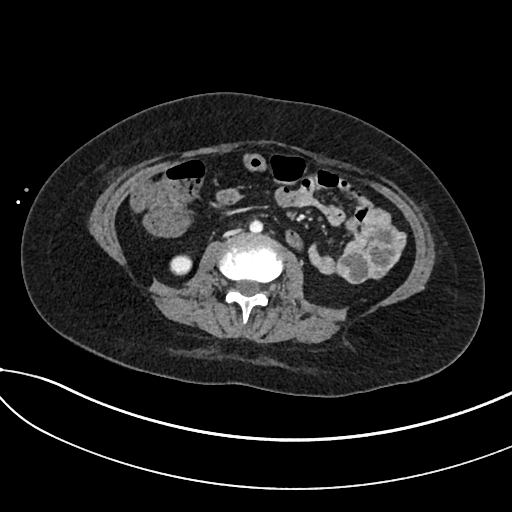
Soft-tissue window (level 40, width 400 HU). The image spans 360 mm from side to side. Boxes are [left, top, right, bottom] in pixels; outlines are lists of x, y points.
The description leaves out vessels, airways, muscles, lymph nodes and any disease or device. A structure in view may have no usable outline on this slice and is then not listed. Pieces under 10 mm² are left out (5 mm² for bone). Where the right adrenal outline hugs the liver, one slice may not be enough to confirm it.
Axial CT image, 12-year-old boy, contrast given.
On this slice:
Small intestine: [216, 188, 244, 206]; outline 249,153 258,154 266,161 268,155 274,153 299,156 307,163 306,175 327,169 344,177 373,203 389,212 393,225 407,234 398,261 382,278 370,278 356,285 337,274 324,275 308,259 311,244 315,242 320,254 335,260 354,235 346,230 343,223 332,226 314,206 277,205 275,194 279,185 270,172 252,171 246,167 243,155 with a hole 330,187 337,187 356,197 358,205 351,217 348,218 341,208 324,206 314,198 315,190
Large intestine: outline 195,157 203,162 206,170 199,195 188,205 193,215 190,228 182,235 173,238 150,235 143,225 147,211 144,209 135,213 132,210 132,191 142,180; [285, 228, 303, 253]
Right kidney: [169, 254, 192, 277]
Bones: [221, 248, 281, 281]; outline 230,292 238,292 246,297 251,297 256,294 262,294 267,299 267,302 264,305 254,305 250,309 247,316 247,321 245,322 243,320 244,316 241,306 236,301 228,301 226,299 226,296
Skin surface: outline 212,92 252,94 344,112 393,137 428,166 455,202 469,228 481,261 485,286 477,329 467,347 451,364 420,381 347,397 290,395 247,385 186,383 133,371 71,343 42,318 28,295 20,254 30,206 44,183 71,154 114,124 164,102